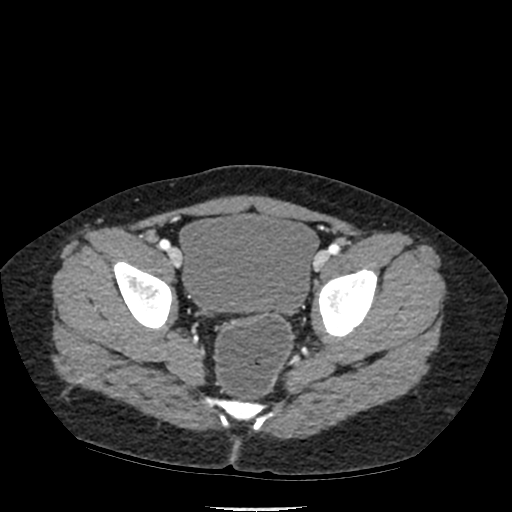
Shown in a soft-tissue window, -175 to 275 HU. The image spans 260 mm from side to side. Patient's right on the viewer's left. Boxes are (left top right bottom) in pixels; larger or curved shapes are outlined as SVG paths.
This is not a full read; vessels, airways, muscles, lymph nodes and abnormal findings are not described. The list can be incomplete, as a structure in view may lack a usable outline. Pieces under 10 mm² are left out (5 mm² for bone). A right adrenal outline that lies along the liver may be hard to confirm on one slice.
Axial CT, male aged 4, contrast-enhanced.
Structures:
Urinary bladder: outline M235 214L290 220L306 225L316 234L318 243L311 258L308 289L294 310L211 312L198 305L186 290L180 243L183 226Z. The rectum is at outline M262 313L276 314L288 323L292 333L291 348L268 392L254 398L234 395L222 388L217 380L216 339L230 322Z. Bones at (114 261 172 328); outline M208 399L213 401H235L241 403L257 404L262 406V408L254 415L248 418H238L229 413L219 404L215 402L210 404L207 400Z; (254 416 266 429); outline M363 269L373 272L376 276V285L369 309L361 322L350 332L343 336L332 335L326 330L323 323L319 310V294L322 288L331 280L354 274Z. Skin surface: outline M237 164L279 166L311 172L387 198L422 217L469 250L488 268L502 288L506 298L505 311L481 375L448 423L413 455L380 467L324 475H278L158 463L84 441L65 425L40 392L20 353L1 299V265L48 230L113 194L148 182Z.